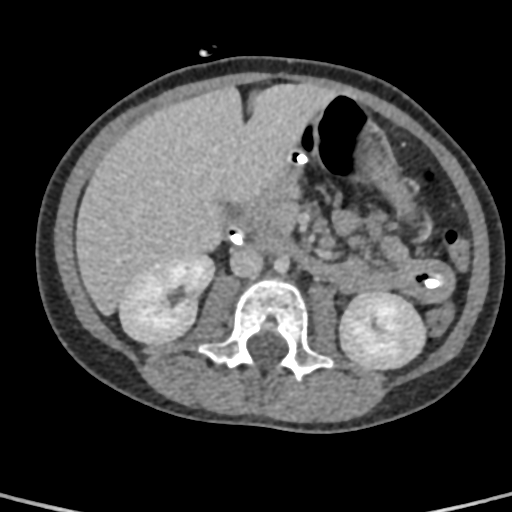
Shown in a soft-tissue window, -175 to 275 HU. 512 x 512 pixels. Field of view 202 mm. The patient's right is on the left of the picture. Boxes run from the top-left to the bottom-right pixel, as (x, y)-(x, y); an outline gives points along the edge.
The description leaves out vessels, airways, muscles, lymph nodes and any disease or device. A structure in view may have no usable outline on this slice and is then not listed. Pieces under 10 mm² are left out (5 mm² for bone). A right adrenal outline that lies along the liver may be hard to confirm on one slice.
Axial CT image, 7-year-old girl, with contrast.
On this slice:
Liver: outline (279, 84) (325, 88) (333, 94) (306, 121) (274, 177) (259, 194) (242, 201) (218, 201) (222, 231) (214, 247) (200, 252) (170, 253) (142, 265) (126, 281) (113, 311) (103, 314) (82, 277) (76, 234) (86, 189) (107, 152) (122, 136) (157, 112) (221, 88) (234, 87) (237, 90) (241, 117) (245, 122) (249, 118) (248, 102) (252, 92)
Stomach: outline (367, 137) (375, 139) (382, 146) (395, 166) (415, 205) (416, 212) (413, 219) (408, 219) (402, 215) (364, 171) (360, 163) (359, 153) (362, 141)
Pancreas: outline (293, 180) (296, 180) (300, 187) (299, 196) (297, 200) (299, 204) (299, 210) (297, 220) (293, 229) (289, 234) (285, 235) (276, 225) (274, 221) (274, 215) (286, 200) (286, 188)
Duodenum: (224, 219)-(247, 245); outline (293, 149) (302, 151) (307, 156) (309, 160) (308, 163) (285, 184) (275, 188) (272, 187) (272, 182) (284, 162) (286, 155) (290, 150)
Small bowel: outline (282, 187) (285, 197) (271, 219) (282, 235) (291, 238) (308, 254) (324, 262) (344, 263) (348, 254) (354, 252) (373, 265) (384, 264) (386, 260) (378, 244) (364, 225) (349, 235) (339, 236) (332, 220) (332, 213) (336, 210) (348, 210) (362, 217) (374, 212) (383, 221) (385, 232) (397, 236) (411, 257) (438, 259) (450, 267) (455, 276) (452, 291) (445, 298) (432, 302) (396, 290) (344, 291) (302, 269) (290, 257) (268, 255) (257, 250) (251, 244) (242, 220) (243, 205) (256, 199) (267, 188) (275, 190)
Large bowel: outline (338, 93) (355, 99) (367, 110) (370, 117) (370, 131) (361, 140) (357, 154) (359, 167) (367, 182) (352, 181) (327, 172) (312, 154) (298, 146) (298, 140) (307, 122); (421, 166)-(436, 184); (425, 301)-(454, 337); (442, 226)-(469, 273)
Right kidney: outline (188, 253) (205, 255) (213, 262) (213, 273) (197, 298) (192, 323) (181, 335) (167, 341) (149, 343) (135, 339) (123, 328) (119, 315) (120, 299) (127, 283) (139, 270) (160, 258)
Left kidney: outline (367, 292) (386, 292) (399, 296) (414, 308) (423, 322) (425, 338) (421, 349) (399, 367) (365, 367) (353, 362) (342, 350) (339, 338) (342, 315) (352, 299)
Bone: outline (264, 280) (281, 280) (298, 290) (305, 305) (307, 346) (312, 352) (330, 358) (333, 363) (331, 367) (317, 367) (304, 373) (298, 380) (289, 367) (281, 364) (289, 351) (286, 339) (270, 329) (260, 328) (246, 340) (251, 363) (241, 362) (230, 367) (225, 361) (215, 361) (199, 350) (206, 344) (220, 345) (228, 340) (234, 329) (240, 298) (249, 288)
Body surface (skin): outline (230, 56) (305, 58) (376, 76) (404, 92) (430, 114) (461, 147) (485, 181) (510, 247) (510, 252) (506, 251) (506, 270) (510, 269) (510, 274) (481, 354) (465, 376) (430, 405) (392, 421) (341, 433) (296, 433) (198, 421) (155, 409) (109, 387) (91, 375) (56, 336) (40, 296) (34, 251) (40, 206) (58, 163) (72, 143) (103, 112) (134, 90) (179, 68)